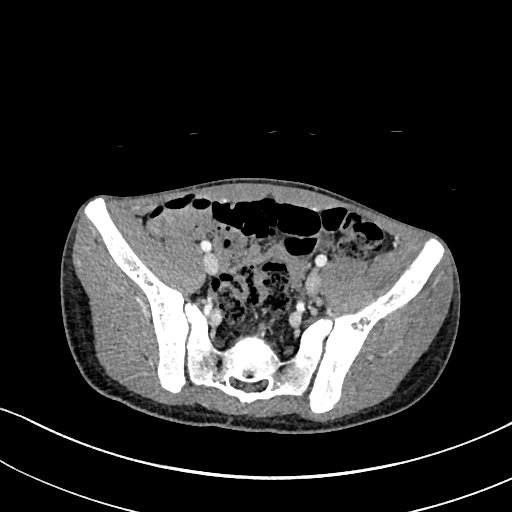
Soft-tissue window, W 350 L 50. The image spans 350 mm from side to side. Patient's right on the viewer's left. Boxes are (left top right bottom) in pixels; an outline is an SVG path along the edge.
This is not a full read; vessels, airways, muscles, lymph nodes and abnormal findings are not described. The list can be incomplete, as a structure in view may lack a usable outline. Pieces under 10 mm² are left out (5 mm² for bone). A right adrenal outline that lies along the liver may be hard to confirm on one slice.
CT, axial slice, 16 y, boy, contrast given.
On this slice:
Small intestine at outline M189 193L213 201L274 198L306 206L318 212L323 232L332 234L334 239L327 251L316 253L311 258L305 279L297 289L291 288L290 267L282 259L246 262L220 270L209 239L158 237L146 227L148 216L156 206Z. Large intestine: outline M268 260L282 261L289 270L288 293L291 305L287 313L279 319H272L265 311L253 309L243 323L228 325L212 297L209 280L226 270Z; outline M339 205L365 216L382 228L385 234V241L378 253L365 259H360L342 255L338 252L337 243L342 233L339 230L333 232L324 231L320 212Z. The skeleton is at outline M100 198L113 224L138 259L163 284L182 295V311L185 312L188 303L196 306L204 316L209 343L219 354L228 352L243 339L255 337L268 346L281 362L288 361L297 355L302 335L312 324L328 319L333 329L336 318L355 314L385 295L410 269L431 239L441 245L443 252L419 291L371 327L344 376L338 400L327 411H313L310 394L326 351L328 333L321 341V352L309 381L299 394H277L242 402L237 396L215 386L198 384L191 379L187 347L183 358L185 381L179 391L172 392L163 387L158 376L159 346L147 296L115 262L85 212L91 202Z with a hole M230 376L245 381L266 378L269 383L262 392L246 393L229 384Z. The outer skin contour is at outline M230 178H271L310 184L431 232L444 242L453 257L459 280V320L447 362L421 398L397 413L355 427L317 435H284L199 427L161 419L106 397L85 380L68 345L60 301L62 254L79 209L95 196L177 192Z.